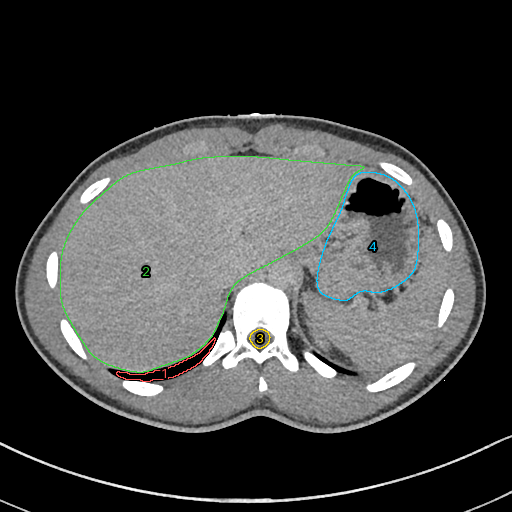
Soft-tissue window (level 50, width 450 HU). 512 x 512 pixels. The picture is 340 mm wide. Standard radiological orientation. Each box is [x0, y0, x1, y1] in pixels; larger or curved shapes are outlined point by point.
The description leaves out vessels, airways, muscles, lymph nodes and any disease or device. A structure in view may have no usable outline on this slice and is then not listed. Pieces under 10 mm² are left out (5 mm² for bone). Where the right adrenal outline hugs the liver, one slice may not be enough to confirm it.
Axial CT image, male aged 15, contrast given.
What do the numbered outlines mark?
1: right lung
2: liver
3: spinal canal
4: stomach
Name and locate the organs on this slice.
- Spinal canal: [249, 329, 270, 348]
- Right lung: outline 214,337 215,340 212,347 199,363 190,369 173,377 169,377 166,379 153,379 150,381 142,381 139,379 125,379 116,374 117,371 127,372 130,374 144,374 147,372 152,372 154,370 160,370 162,368 173,366 198,353
- Liver: outline 214,156 257,156 364,167 351,177 331,221 318,236 248,274 233,286 212,336 191,355 143,372 120,369 100,361 88,351 76,333 60,298 60,260 70,230 82,212 123,176
- Spleen: outline 428,228 433,231 445,255 447,279 427,346 419,356 399,365 379,369 361,367 309,317 304,295 309,290 329,302 369,311 389,306 415,279 422,264
- Stomach: outline 360,172 384,174 395,180 409,196 418,224 417,260 409,277 395,287 381,292 364,290 347,300 339,300 319,291 317,271 349,184
- Left adrenal gland: outline 306,318 315,325 328,341 331,348 328,348 327,351 324,351 310,335 306,325
- Skeleton: [46, 252, 58, 287]; outline 63,319 70,325 80,341 82,349 86,355 85,358 77,354 64,337 60,327 60,323; outline 104,178 109,178 109,181 105,187 89,201 82,203 80,201 80,198 84,191 93,183; [123, 381, 162, 396]; outline 254,283 264,283 280,289 287,298 289,318 286,343 297,361 298,368 295,371 286,368 274,355 260,363 253,358 245,357 235,366 225,368 222,361 229,351 209,365 203,363 222,332 229,331 234,342 237,342 233,323 236,297 243,288 with a hole 257,326 264,327 274,336 274,340 260,352 246,340 248,333; [259, 377, 267, 391]; outline 306,352 310,353 333,369 335,371 335,374 330,378 320,375 305,358; outline 410,362 414,364 413,369 409,375 400,382 383,390 375,392 368,390 367,386 369,384 376,382 391,371; outline 383,162 393,164 403,170 411,178 412,182 410,184 404,183 389,174 381,166 381,163; [437, 219, 452, 251]; outline 448,289 450,289 453,292 454,300 448,316 442,325 439,327 439,310 443,296
- Outer skin contour: outline 230,114 309,116 383,136 409,151 429,169 466,223 477,248 485,280 485,305 479,327 450,370 423,395 392,415 337,433 307,431 269,417 251,417 211,431 164,429 124,417 88,399 59,376 28,339 16,306 16,277 20,261 37,227 74,179 100,155 139,134 186,118